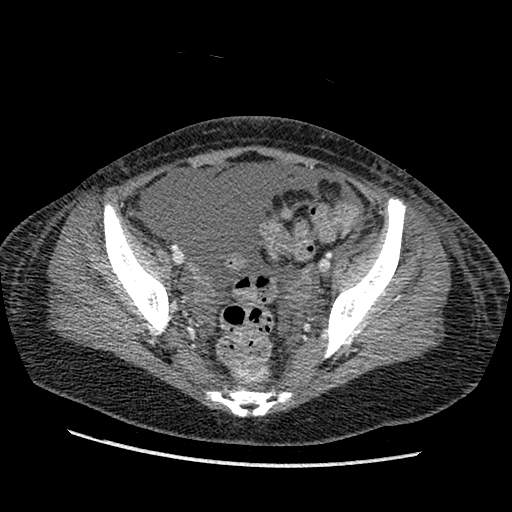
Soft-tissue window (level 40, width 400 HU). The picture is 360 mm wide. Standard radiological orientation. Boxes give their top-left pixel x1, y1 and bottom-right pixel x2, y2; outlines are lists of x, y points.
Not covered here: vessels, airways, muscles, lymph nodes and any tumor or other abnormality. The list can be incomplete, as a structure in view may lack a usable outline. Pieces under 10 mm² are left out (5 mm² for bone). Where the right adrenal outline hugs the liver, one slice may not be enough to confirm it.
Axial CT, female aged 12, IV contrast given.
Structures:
[{"structure": "rectum", "location": ["outline [240, 301, 265, 306, 274, 319, 270, 335, 271, 369, 266, 377, 254, 381, 242, 381, 233, 377, 229, 369, 218, 361, 215, 353, 215, 345, 220, 336, 220, 312, 226, 305]"]},
{"structure": "large intestine", "location": ["x1=218 y1=252 x2=277 y2=303", "outline [314, 200, 321, 200, 330, 205, 339, 201, 357, 203, 362, 208, 361, 220, 340, 241, 318, 246, 310, 259, 296, 263, 286, 259, 278, 263, 262, 246, 259, 236, 260, 225, 272, 218, 290, 230, 294, 217, 303, 216, 307, 205]"]},
{"structure": "skeleton", "location": ["outline [108, 205, 114, 210, 126, 241, 138, 263, 165, 288, 168, 300, 168, 319, 160, 330, 149, 327, 151, 324, 133, 303, 122, 283, 118, 283, 117, 275, 111, 267, 104, 230, 104, 212]", "outline [242, 389, 246, 392, 258, 392, 264, 394, 270, 393, 270, 396, 265, 401, 274, 403, 265, 413, 259, 415, 255, 415, 253, 413, 253, 411, 260, 405, 256, 403, 254, 400, 247, 403, 240, 403, 238, 405, 242, 409, 247, 411, 245, 415, 241, 416, 234, 413, 224, 403, 214, 401, 211, 398, 211, 394, 208, 393, 219, 392, 222, 398, 234, 401, 235, 400, 230, 394, 235, 393, 237, 391, 241, 391]", "x1=279 y1=392 x2=290 y2=401", "outline [391, 199, 397, 200, 405, 207, 400, 252, 395, 271, 354, 331, 351, 331, 341, 341, 339, 347, 327, 356, 331, 340, 328, 335, 324, 334, 328, 333, 333, 303, 343, 291, 359, 283, 377, 259, 386, 238, 389, 223, 388, 206]"]},
{"structure": "outer skin contour", "location": ["outline [229, 116, 290, 118, 320, 126, 364, 146, 430, 189, 488, 246, 510, 279, 510, 296, 487, 363, 465, 396, 420, 421, 380, 427, 332, 443, 306, 447, 252, 447, 191, 441, 140, 429, 59, 397, 34, 381, 16, 344, 1, 295, 1, 240, 25, 218, 121, 156, 180, 128]"]}]